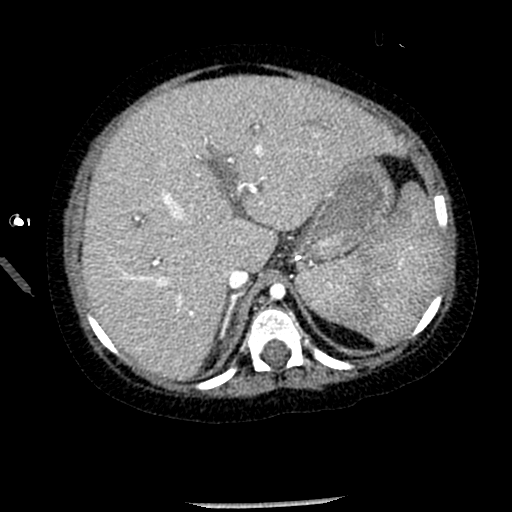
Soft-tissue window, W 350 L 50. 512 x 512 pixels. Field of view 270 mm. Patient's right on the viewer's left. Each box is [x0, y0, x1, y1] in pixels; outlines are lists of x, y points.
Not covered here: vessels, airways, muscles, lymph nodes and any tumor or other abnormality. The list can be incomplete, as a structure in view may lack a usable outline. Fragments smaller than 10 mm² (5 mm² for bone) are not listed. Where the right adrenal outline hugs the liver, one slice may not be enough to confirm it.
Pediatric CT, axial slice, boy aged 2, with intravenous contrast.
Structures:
- Spinal canal: [262, 342, 288, 364]
- Liver: outline 235,76 284,78 332,92 390,126 405,141 408,151 404,156 376,153 347,163 307,217 296,227 281,229 254,216 244,201 248,196 261,194 263,183 271,174 265,171 250,179 242,178 239,174 240,155 218,146 207,133 200,131 199,162 222,205 236,220 267,231 277,240 259,270 253,272 235,266 228,272 221,313 207,353 193,376 175,379 146,367 123,351 107,334 94,311 83,268 88,195 103,150 139,108 181,86
- Spleen: outline 406,182 420,186 441,234 443,276 436,295 413,328 400,339 381,345 360,331 330,321 314,311 298,291 295,280 306,270 341,260 352,253 394,210
- Stomach: outline 366,159 381,163 389,173 395,193 391,211 355,247 323,260 295,261 294,249 330,188 350,165
- Right adrenal gland: outline 244,290 245,292 239,295 235,300 225,328 224,337 219,338 223,320 231,300 231,295 237,294
- Bones: outline 90,317 97,322 112,343 116,351 111,350 99,339 90,323; [198, 369, 234, 389]; outline 266,310 277,310 290,318 299,335 302,357 302,362 299,365 287,366 292,355 292,350 283,340 273,337 262,346 258,354 258,357 269,367 269,369 261,371 255,369 248,340 252,332 254,321; [315, 350, 349, 369]; outline 437,297 439,297 440,299 434,315 421,330 414,333 417,325 430,304; [434, 196, 446, 225]
- Skin surface: outline 232,43 281,44 328,56 404,99 426,120 441,142 467,201 479,273 475,305 465,334 453,352 424,377 340,409 212,424 161,417 130,407 96,387 72,357 54,314 46,270 50,200 60,166 72,141 100,102 136,70 178,51